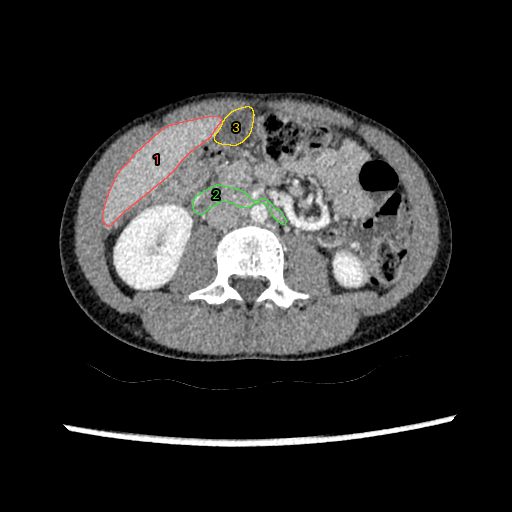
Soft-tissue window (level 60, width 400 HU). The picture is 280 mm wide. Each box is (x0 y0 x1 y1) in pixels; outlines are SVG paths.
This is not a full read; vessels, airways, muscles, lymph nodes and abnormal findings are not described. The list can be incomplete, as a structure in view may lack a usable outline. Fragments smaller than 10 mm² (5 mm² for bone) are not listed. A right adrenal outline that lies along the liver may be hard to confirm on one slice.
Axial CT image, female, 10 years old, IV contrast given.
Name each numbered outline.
1: liver
2: duodenum
3: gallbladder
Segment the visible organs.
- Liver: outline M207 116L221 118L211 136L192 150L166 178L107 226L102 221L106 197L117 173L133 154L164 127Z
- Gallbladder: (214 106 254 145)
- Duodenum: outline M216 184L237 188L247 194L252 200H258L261 198L268 200L275 208L279 209L282 212L286 220L285 224L277 221L267 206L262 202L255 203L245 208L227 201H222L210 207L203 214L195 212L192 207L194 197Z
- Small intestine: outline M345 136L355 138L373 154L390 162L402 187L404 228L381 236L366 257L347 246L323 250L315 243L312 234L331 224L334 213L327 195L313 181L289 179L249 192L218 179L222 170L235 160L284 165L329 152Z
- Large intestine: outline M211 140L227 153L229 160L219 170L213 181L194 194L187 205L172 201L149 203L118 229L111 230L136 203L167 179L192 152Z; outline M269 109L328 124L337 131L338 139L330 148L319 153L284 163L268 162L260 152L262 142L257 134L256 122L258 114Z; (366 232 410 290)
- Right kidney: outline M161 203H173L183 207L192 217L191 228L170 280L155 289H135L128 286L116 270L113 263L114 245L124 228L139 212Z
- Left kidney: (332 248 369 288)
- Skeleton: outline M247 226L266 229L277 238L283 252L284 283L292 291L306 294V298H296L287 307L279 306L269 298L258 301L257 299L269 287V279L262 275L234 273L227 278L228 285L241 299L228 298L222 303H208L204 299L188 297L191 293L207 287L216 278V251L223 238L234 230Z
- Outer skin contour: outline M218 90L318 95L379 122L416 152L443 195L451 228V252L437 293L413 320L379 341L328 357L296 361H195L166 357L129 345L99 327L81 309L68 288L60 259L62 215L79 172L107 138L135 118L174 100Z